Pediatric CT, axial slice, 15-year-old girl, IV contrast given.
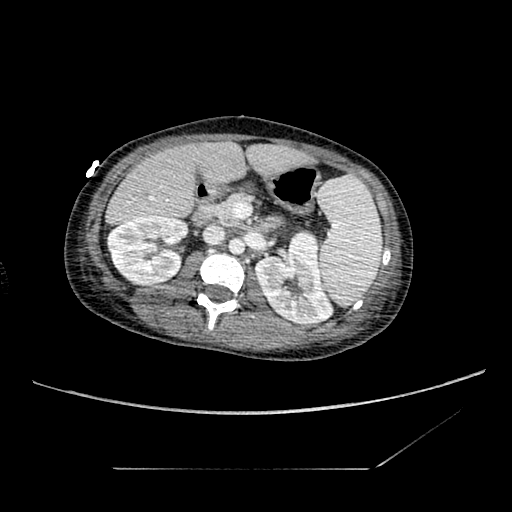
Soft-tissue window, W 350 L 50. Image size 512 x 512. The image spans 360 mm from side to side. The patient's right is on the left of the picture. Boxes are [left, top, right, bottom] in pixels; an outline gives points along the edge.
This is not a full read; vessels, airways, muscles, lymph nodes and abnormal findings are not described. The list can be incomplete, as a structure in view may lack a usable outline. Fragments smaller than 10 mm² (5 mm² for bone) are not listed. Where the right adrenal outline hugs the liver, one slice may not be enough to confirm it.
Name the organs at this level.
Spinal canal, liver, spleen, stomach, pancreas, duodenum, small intestine, right kidney and left kidney.
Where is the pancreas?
Outline 234,193 249,194 259,200 259,203 241,201 231,209 230,212 237,219 240,220 234,226 225,225 221,223 200,208 201,205 210,202 221,202.
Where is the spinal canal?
Outline 213,284 220,285 228,289 230,292 229,298 221,302 213,301 206,294 206,287.
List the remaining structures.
Liver: outline 206,141 232,141 243,151 250,144 286,146 315,158 317,162 291,165 262,176 246,160 245,174 228,183 212,183 198,174 193,185 193,209 185,217 154,212 130,217 118,224 106,222 110,199 134,168 168,148
Spleen: outline 343,174 357,177 371,195 382,236 381,259 373,282 361,297 345,307 330,298 322,280 318,258 330,224 317,201 319,188 327,180
Stomach: outline 245,180 249,180 256,185 256,193 249,193 243,189 239,189 231,191 219,197 217,195 216,191 219,186 232,187 239,182; outline 299,165 312,166 320,173 320,178 315,188 313,207 306,214 294,213 283,208 275,201 266,186 266,180 271,176
Duodenum: outline 197,210 210,216 211,222 199,227 195,226 191,222 190,216 193,212; outline 201,181 215,186 215,197 207,202 199,204 195,198 195,187 197,183; [237, 223, 257, 230]
Small intestine: outline 275,212 279,212 285,216 285,223 275,231 261,231 259,228 259,223 264,218
Right kidney: outline 145,215 175,218 187,225 184,238 163,245 180,257 177,271 169,279 155,284 139,284 123,276 114,265 107,246 107,236 114,228
Left kidney: outline 304,232 315,239 319,278 333,310 328,318 313,324 297,323 277,313 265,297 255,273 256,264 260,260 271,256 284,257 292,237
Skeleton: outline 200,294 205,295 211,302 215,304 220,304 229,300 235,300 237,305 229,312 220,312 216,316 212,328 209,328 209,312 205,306 199,304 197,301 197,298; outline 214,254 225,255 231,258 232,257 238,262 242,268 243,279 239,289 236,292 220,283 207,283 203,280 200,273 200,268 204,261; [354, 300, 361, 308]; [383, 251, 389, 263]
Outer skin contour: outline 219,116 251,116 313,132 362,155 387,177 409,221 413,264 403,303 383,330 365,342 329,357 312,361 268,361 146,337 104,319 79,300 66,274 66,229 78,194 104,158 142,136